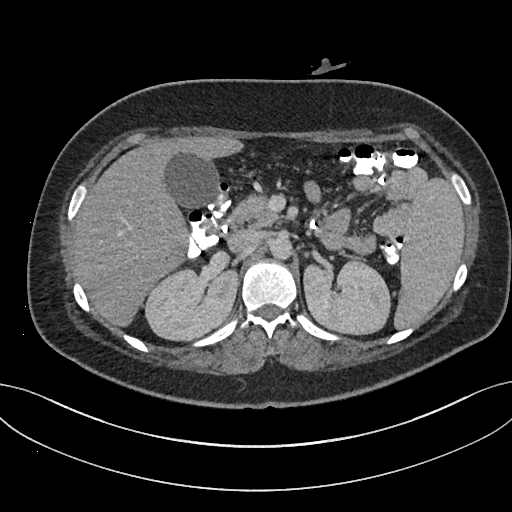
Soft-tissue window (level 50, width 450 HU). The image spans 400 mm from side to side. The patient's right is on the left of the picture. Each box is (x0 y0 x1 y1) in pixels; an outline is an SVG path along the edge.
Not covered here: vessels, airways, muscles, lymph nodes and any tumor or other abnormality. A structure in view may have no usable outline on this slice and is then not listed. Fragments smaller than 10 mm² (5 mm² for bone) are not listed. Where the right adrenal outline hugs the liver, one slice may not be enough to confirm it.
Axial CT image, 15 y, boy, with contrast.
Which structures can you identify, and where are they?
| Organ or tissue | Where |
|---|---|
| Vertebral canal | (259 304 278 320) |
| Liver | outline M176 137L233 138L239 140L242 147L237 152L218 157L192 150H176L165 160L161 172L162 186L187 225V255L149 290L131 322L117 326L98 310L82 285L75 257L76 220L95 183L119 158L145 144Z |
| Gallbladder | outline M180 151L200 154L210 160L216 169L218 178L216 192L213 198L203 206L189 207L181 205L168 194L164 187V166L172 154Z |
| Spleen | outline M432 178L448 183L461 203V255L453 278L439 301L411 325L396 329L394 315L401 286L400 257L410 212L416 195Z |
| Pancreas | (233 194 278 227) |
| Duodenum | (218 214 237 239) |
| Small bowel | (303 180 321 204); outline M415 167L423 169L427 179L412 199L405 235L395 233L384 236L376 233L375 250L360 255L345 247H339L334 251L328 250L321 239L310 230L308 225L310 217L330 216L338 209L347 208L351 213L350 221L343 235L350 237L368 235L373 230L375 217L397 204L409 201L387 200L378 183L365 190H357L352 179L357 176L373 177L384 172L390 176L393 170L404 171Z |
| Large bowel | outline M222 180H225L228 183V194L231 203L226 211V216L222 217L217 224L218 241L203 249L197 257L190 258L188 257V250L189 238L192 229L187 220L188 212L193 209L207 206L216 196L219 183Z; (336 144 419 175); (378 234 404 265) |
| Right kidney | outline M183 270H190L196 274L193 302L197 305L204 299L211 281L227 270L234 271L237 275V291L229 314L214 329L193 339H166L152 330L146 317V304L157 285Z |
| Left kidney | outline M348 261L366 264L382 278L387 287L389 313L384 325L374 332L348 334L335 331L319 323L308 309L303 284L305 267L309 264L320 267L327 286L338 293L341 287L337 278Z |
| Bone | outline M80 186H82L85 190L83 199L75 214L70 218L68 216L70 202L72 200L74 193L75 199L77 201L80 198L82 194L81 190L79 189Z; outline M76 284L80 286L85 294L88 305L87 310L84 309L75 298L74 286Z; outline M125 335L139 340L147 350L144 351L134 347L124 338Z; outline M233 321H235V326L233 330L224 338L205 345H195L200 340L209 337Z; (242 263 295 311); outline M285 313L289 315V318L294 322V324L292 325L288 319H286L283 323H277L270 337L268 336L267 332L261 324H255L251 320H249L242 326V324L247 320L248 314H251L255 317H260L269 323L278 316L283 315Z; outline M298 316L305 317L316 327L329 334L334 335L336 339H324L311 334L300 323L297 318Z; outline M408 329H410L411 332L407 336L397 341L388 343V340L394 334Z; outline M454 175L456 176L455 183L464 197L466 196V194L460 180L465 185L469 194V203H465L456 190L452 181V177Z; (453 265 466 289) |
| Body surface (skin) | outline M324 66L338 78L389 84L426 98L454 118L482 150L501 190L511 225L510 298L492 332L451 357L379 389L316 405L262 409L201 407L153 397L99 377L53 349L38 332L30 313L28 250L34 216L48 175L75 133L107 106L150 86L213 78L299 80L312 76Z |